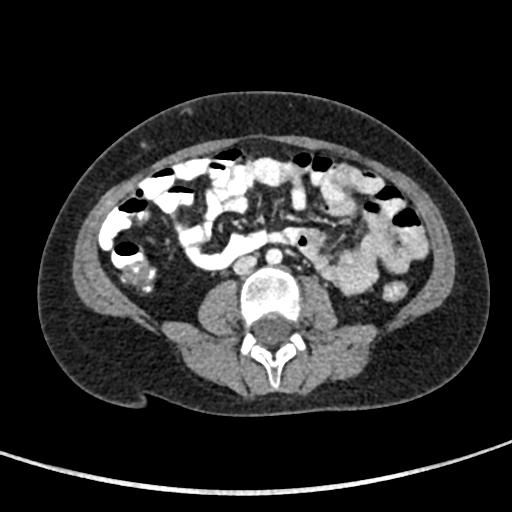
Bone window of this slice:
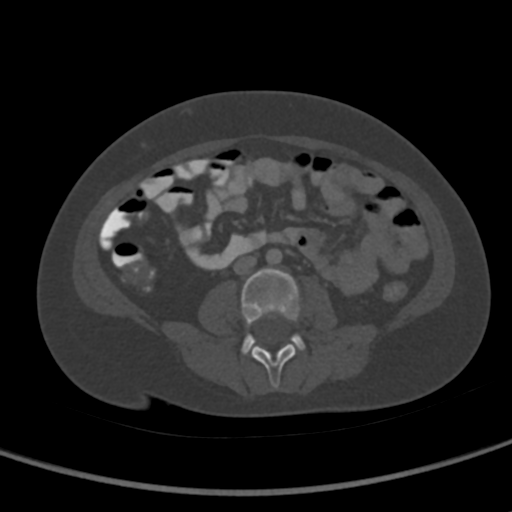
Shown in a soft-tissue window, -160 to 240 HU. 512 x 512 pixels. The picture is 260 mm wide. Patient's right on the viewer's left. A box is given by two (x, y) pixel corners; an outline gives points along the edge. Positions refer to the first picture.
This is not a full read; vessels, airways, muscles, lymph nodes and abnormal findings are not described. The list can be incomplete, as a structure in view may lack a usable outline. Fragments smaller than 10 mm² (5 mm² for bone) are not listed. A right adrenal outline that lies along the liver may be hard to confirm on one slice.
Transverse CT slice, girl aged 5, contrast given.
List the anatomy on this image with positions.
[{"structure": "small bowel", "location": ["outline (236, 146) (253, 158) (267, 156) (288, 161) (295, 152) (307, 150) (342, 160) (360, 170) (372, 170) (388, 184) (397, 187) (416, 210) (427, 236) (427, 257) (422, 261) (413, 260) (407, 271) (400, 274) (386, 271) (378, 258) (378, 280) (354, 296) (345, 295) (322, 277) (302, 252) (290, 244) (268, 242) (238, 255) (223, 269) (203, 269) (188, 258) (172, 219) (153, 201) (147, 204) (148, 214) (144, 222) (137, 221) (133, 214) (127, 215) (125, 218) (131, 223) (114, 234) (111, 247) (106, 250) (100, 245) (100, 228) (112, 207) (130, 195) (142, 198) (145, 192) (138, 184) (148, 174) with a hole (304, 173) (321, 192) (322, 201) (318, 206) (321, 211) (334, 217) (360, 217) (365, 221) (368, 233) (362, 240) (348, 249) (323, 254) (320, 248) (326, 235) (324, 231) (313, 227) (286, 227) (271, 233) (265, 229) (246, 234) (232, 232) (221, 252) (206, 254) (200, 250) (211, 237) (211, 226) (217, 215) (224, 211) (242, 214) (246, 210) (248, 201) (244, 193) (255, 179) (272, 187) (288, 181) (292, 185) (292, 206) (304, 210) (306, 195) (301, 178) with a hole (202, 174) (211, 183) (205, 189) (206, 210) (198, 222) (191, 224) (177, 207) (193, 205) (195, 188) (174, 182) (178, 178) (192, 180)"]},
{"structure": "large bowel", "location": ["(110, 240)-(156, 293)", "(134, 186)-(144, 198)", "(382, 278)-(407, 302)"]},
{"structure": "bone", "location": ["(241, 269)-(299, 324)", "outline (248, 334) (250, 334) (255, 340) (253, 344) (255, 346) (257, 345) (269, 352) (271, 355) (271, 360) (273, 362) (276, 360) (277, 352) (282, 347) (286, 344) (293, 343) (290, 339) (293, 335) (297, 334) (301, 338) (304, 348) (299, 349) (296, 347) (294, 355) (283, 364) (278, 375) (279, 380) (276, 387) (271, 383) (270, 376) (265, 366) (251, 355) (251, 351) (250, 350) (245, 354) (242, 352) (242, 345) (244, 339)"]},
{"structure": "body surface (skin)", "location": ["outline (233, 91) (296, 92) (327, 98) (360, 110) (411, 143) (454, 190) (466, 208) (483, 248) (489, 279) (489, 311) (475, 352) (445, 384) (416, 399) (375, 409) (243, 417) (199, 413) (162, 402) (132, 407) (115, 405) (83, 390) (59, 366) (46, 343) (39, 321) (38, 273) (52, 225) (72, 188) (104, 150) (139, 123) (187, 100)"]}]